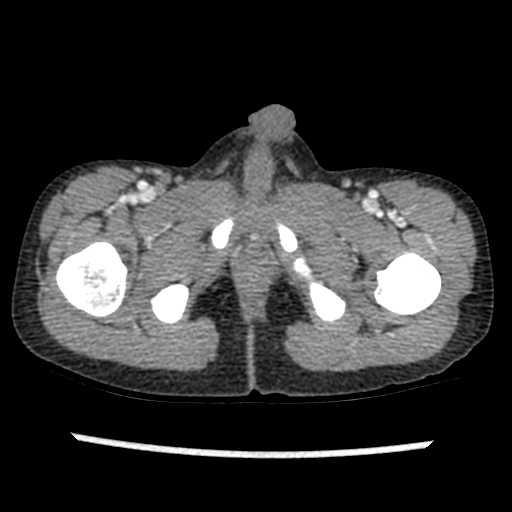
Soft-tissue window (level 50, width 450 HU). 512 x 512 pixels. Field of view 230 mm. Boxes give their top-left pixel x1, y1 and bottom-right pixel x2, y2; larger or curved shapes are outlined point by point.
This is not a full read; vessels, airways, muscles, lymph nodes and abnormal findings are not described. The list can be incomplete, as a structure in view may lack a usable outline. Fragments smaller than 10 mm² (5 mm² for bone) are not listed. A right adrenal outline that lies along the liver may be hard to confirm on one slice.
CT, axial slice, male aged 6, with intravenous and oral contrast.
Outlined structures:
[{"structure": "upper right femur", "location": ["outline [97, 243, 111, 245, 125, 268, 123, 297, 112, 311, 102, 315, 91, 313, 73, 303, 57, 280, 60, 264, 66, 258]"]},
{"structure": "rectum", "location": ["x1=245 y1=261 x2=259 y2=283"]},
{"structure": "upper left femur", "location": ["outline [405, 254, 414, 254, 426, 261, 436, 270, 440, 278, 439, 291, 434, 300, 425, 308, 412, 313, 393, 311, 375, 298, 378, 274, 384, 271, 393, 260]"]},
{"structure": "remaining bones", "location": ["x1=151 y1=284 x2=188 y2=323", "x1=212 y1=218 x2=232 y2=248", "x1=278 y1=224 x2=297 y2=252", "x1=294 y1=258 x2=310 y2=277", "x1=310 y1=282 x2=345 y2=321"]},
{"structure": "body surface (skin)", "location": ["outline [269, 106, 288, 111, 312, 152, 332, 168, 381, 167, 423, 172, 451, 182, 472, 200, 485, 226, 493, 278, 492, 315, 481, 340, 456, 363, 425, 379, 325, 397, 248, 395, 204, 398, 137, 393, 87, 379, 35, 355, 23, 343, 14, 326, 12, 290, 28, 219, 48, 184, 74, 166, 97, 160, 188, 163, 257, 111]"]}]